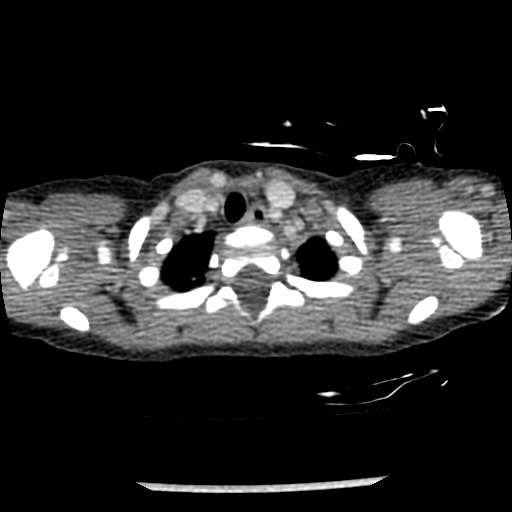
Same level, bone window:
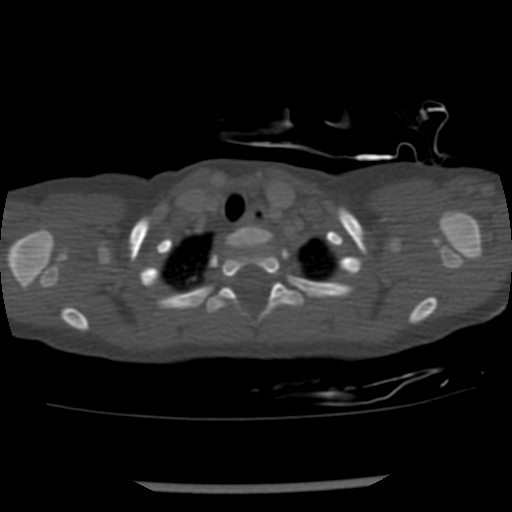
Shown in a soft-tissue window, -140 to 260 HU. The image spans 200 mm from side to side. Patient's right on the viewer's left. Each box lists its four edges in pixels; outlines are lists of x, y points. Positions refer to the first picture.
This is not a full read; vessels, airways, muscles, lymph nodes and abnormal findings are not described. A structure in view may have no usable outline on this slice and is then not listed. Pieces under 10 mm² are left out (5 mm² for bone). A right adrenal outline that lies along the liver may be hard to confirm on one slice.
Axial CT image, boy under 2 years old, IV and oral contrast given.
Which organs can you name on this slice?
Right lung, spinal canal, esophagus and left lung.
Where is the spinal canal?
Outline (250, 263) (260, 268) (267, 276) (269, 281) (269, 291) (265, 299) (258, 307) (252, 309) (244, 306) (241, 302) (240, 297) (235, 288) (234, 281) (242, 267).
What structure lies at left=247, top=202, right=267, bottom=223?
Esophagus.
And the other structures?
- Right lung: outline (206, 233) (212, 234) (212, 240) (207, 262) (201, 277) (198, 278) (193, 275) (182, 288) (175, 287) (166, 282) (162, 272) (166, 260) (172, 251) (183, 239) (189, 236) (199, 236)
- Left lung: outline (314, 238) (321, 240) (326, 245) (335, 260) (335, 267) (333, 271) (323, 279) (312, 279) (307, 277) (304, 274) (298, 259) (299, 250)
- Bones: outline (40, 229) (48, 231) (53, 237) (53, 249) (47, 267) (57, 265) (58, 279) (54, 285) (43, 287) (39, 283) (40, 273) (24, 289) (15, 279) (7, 264) (6, 258) (8, 250) (16, 240); left=56, top=249, right=67, bottom=261; left=60, top=306, right=88, bottom=330; left=98, top=247, right=109, bottom=263; left=128, top=217, right=150, bottom=261; left=139, top=266, right=158, bottom=286; left=156, top=238, right=172, bottom=254; outline (204, 286) (211, 286) (212, 290) (204, 300) (196, 307) (187, 307) (183, 309) (162, 308) (157, 303) (160, 299) (166, 296) (190, 292) (192, 290); left=206, top=287, right=238, bottom=312; left=210, top=254, right=218, bottom=267; outline (258, 254) (263, 254) (266, 256) (273, 255) (279, 262) (279, 268) (277, 270) (277, 273) (268, 273) (253, 262) (248, 262) (243, 265) (231, 277) (225, 276) (222, 273) (222, 265) (228, 258) (235, 259) (240, 256) (252, 258) (254, 255); outline (246, 226) (256, 226) (270, 232) (272, 234) (271, 239) (263, 245) (268, 247) (234, 247) (226, 243) (226, 237) (228, 235) (233, 233) (237, 229); outline (276, 282) (281, 283) (290, 290) (296, 290) (299, 292) (304, 299) (303, 303) (299, 306) (291, 306) (285, 304) (276, 306) (271, 312) (260, 318) (260, 314) (266, 308) (268, 303) (268, 297) (270, 295) (272, 285); outline (288, 275) (303, 278) (313, 282) (335, 281) (347, 284) (352, 289) (347, 295) (340, 297) (309, 296) (304, 291) (292, 285) (288, 281); left=326, top=230, right=343, bottom=246; left=336, top=208, right=366, bottom=253; left=339, top=256, right=361, bottom=275; left=389, top=238, right=400, bottom=251; left=408, top=296, right=437, bottom=323; outline (448, 211) (459, 211) (470, 215) (479, 225) (481, 234) (481, 255) (476, 259) (469, 259) (463, 255) (461, 257) (463, 263) (456, 268) (448, 268) (444, 266) (438, 251) (442, 246) (446, 246) (456, 254) (459, 252) (452, 247) (439, 228) (440, 218)
- Skin surface: outline (218, 159) (277, 162) (331, 175) (385, 164) (416, 162) (448, 169) (473, 168) (493, 174) (503, 193) (511, 241) (511, 271) (504, 306) (492, 317) (455, 329) (438, 339) (369, 357) (217, 355) (163, 362) (131, 361) (67, 351) (13, 332) (4, 296) (5, 258) (1, 252) (6, 201) (11, 192) (54, 180) (86, 179) (106, 174) (149, 179) (198, 162)